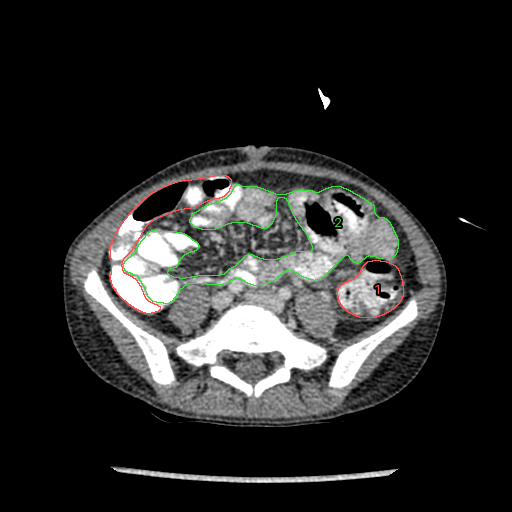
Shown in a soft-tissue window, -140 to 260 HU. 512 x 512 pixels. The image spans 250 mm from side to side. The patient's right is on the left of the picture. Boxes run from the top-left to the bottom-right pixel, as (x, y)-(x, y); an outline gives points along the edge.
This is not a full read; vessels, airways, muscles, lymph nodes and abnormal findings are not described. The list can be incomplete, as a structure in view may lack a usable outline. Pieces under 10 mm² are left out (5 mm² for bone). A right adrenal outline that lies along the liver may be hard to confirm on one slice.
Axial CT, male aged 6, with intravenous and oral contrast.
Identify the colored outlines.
1: large bowel
2: small bowel
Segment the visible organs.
Large bowel: outline (214, 175) (226, 175) (231, 179) (229, 191) (224, 196) (154, 219) (145, 227) (132, 250) (123, 259) (123, 271) (137, 280) (149, 301) (160, 306) (158, 311) (151, 313) (134, 308) (116, 293) (110, 280) (110, 244) (119, 226) (144, 198) (157, 189) (181, 180); outline (372, 260) (386, 261) (398, 268) (402, 279) (403, 296) (393, 309) (382, 315) (359, 317) (342, 307) (338, 300) (337, 290) (341, 284) (354, 278) (367, 261)
Small bowel: outline (236, 184) (257, 186) (276, 194) (295, 190) (318, 192) (331, 186) (346, 188) (373, 204) (375, 213) (390, 222) (398, 239) (397, 252) (392, 257) (383, 258) (369, 255) (358, 263) (345, 255) (323, 277) (315, 280) (287, 270) (273, 281) (261, 285) (239, 278) (223, 284) (189, 283) (169, 303) (152, 301) (138, 277) (123, 268) (124, 261) (151, 230) (181, 232) (198, 243) (196, 250) (185, 254) (176, 267) (168, 270) (170, 275) (180, 278) (223, 274) (247, 254) (276, 259) (295, 251) (312, 249) (283, 197) (277, 199) (276, 215) (266, 228) (232, 222) (215, 229) (201, 229) (189, 222) (194, 212) (225, 198)
Bone: outline (92, 271) (95, 271) (111, 302) (118, 310) (134, 325) (157, 338) (162, 343) (166, 350) (169, 366) (174, 377) (168, 384) (161, 384) (153, 378) (143, 350) (132, 333) (105, 306) (86, 291) (84, 286) (88, 274); outline (239, 305) (260, 306) (269, 311) (294, 336) (323, 349) (325, 358) (308, 369) (290, 367) (288, 380) (266, 388) (257, 397) (253, 392) (248, 395) (212, 376) (211, 369) (214, 366) (223, 367) (253, 388) (286, 366) (286, 358) (280, 351) (221, 349) (215, 354) (213, 362) (199, 365) (178, 354) (176, 349) (180, 345) (206, 334) (229, 310); outline (412, 300) (416, 303) (416, 316) (379, 342) (366, 356) (348, 384) (341, 387) (331, 386) (330, 380) (332, 372) (339, 355) (346, 348) (368, 338) (393, 321)
Body surface (skin): outline (234, 146) (301, 148) (344, 162) (372, 178) (402, 202) (433, 240) (445, 270) (445, 304) (439, 328) (419, 372) (386, 401) (330, 421) (308, 425) (238, 427) (202, 423) (161, 411) (113, 387) (80, 356) (70, 335) (64, 309) (64, 264) (74, 239) (115, 200) (165, 168) (202, 152)